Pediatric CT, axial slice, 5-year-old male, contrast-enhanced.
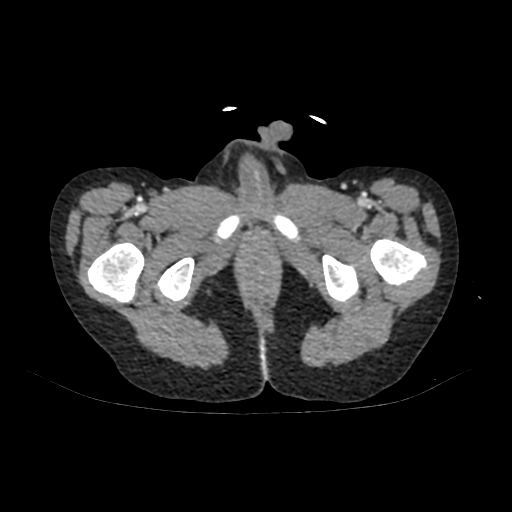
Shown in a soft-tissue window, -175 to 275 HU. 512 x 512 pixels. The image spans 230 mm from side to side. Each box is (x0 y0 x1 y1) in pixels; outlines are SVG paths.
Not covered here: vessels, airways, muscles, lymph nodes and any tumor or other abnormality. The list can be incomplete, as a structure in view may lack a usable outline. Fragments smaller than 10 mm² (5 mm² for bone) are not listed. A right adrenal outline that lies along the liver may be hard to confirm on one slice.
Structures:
[{"structure": "right proximal femur", "location": ["(89 244 143 301)"]},
{"structure": "rectum", "location": ["(245 258 270 296)"]},
{"structure": "left proximal femur", "location": ["(371 240 425 284)"]},
{"structure": "other bones", "location": ["(158 257 194 301)", "(217 216 239 238)", "(274 215 297 238)", "(322 254 358 301)"]},
{"structure": "skin surface", "location": ["outline M271 124H279L286 129L292 152L316 175L329 176L364 166L401 167L426 175L441 188L454 215L458 244L456 278L447 307L407 371L392 385L367 399L319 402L265 392L240 401L210 404L149 393L121 373L84 329L63 296L52 264L49 239L56 200L74 178L99 168L134 167L172 178L191 175L227 145Z"]}]